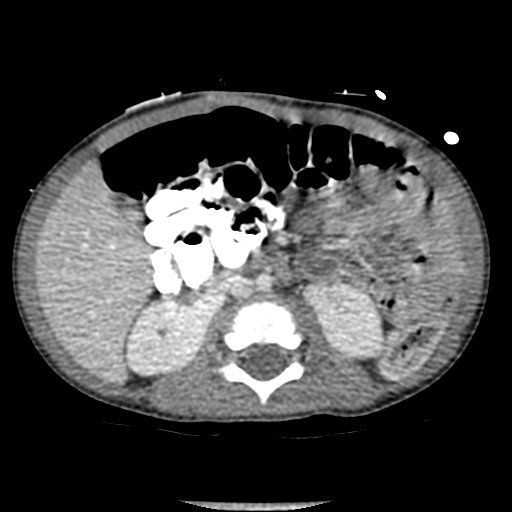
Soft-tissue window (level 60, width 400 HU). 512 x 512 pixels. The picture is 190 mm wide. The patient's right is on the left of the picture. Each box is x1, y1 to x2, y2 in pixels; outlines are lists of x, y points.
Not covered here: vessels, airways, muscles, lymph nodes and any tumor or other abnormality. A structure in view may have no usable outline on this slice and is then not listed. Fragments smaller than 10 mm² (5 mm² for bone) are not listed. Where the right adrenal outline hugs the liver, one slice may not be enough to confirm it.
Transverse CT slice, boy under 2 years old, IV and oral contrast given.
Anatomy:
| Organ or tissue | Where |
|---|---|
| Spinal canal | outline [260, 344, 274, 344, 280, 346, 283, 349, 283, 367, 276, 375, 272, 377, 256, 377, 249, 373, 240, 364, 240, 357, 242, 353, 246, 349] |
| Liver | outline [91, 156, 95, 159, 108, 198, 140, 239, 151, 269, 151, 289, 123, 341, 129, 378, 123, 385, 100, 379, 68, 355, 50, 327, 36, 284, 35, 253, 42, 222, 64, 186]; about 23.3 cm² on this slice |
| Small intestine | outline [322, 122, 348, 126, 386, 140, 414, 156, 431, 175, 453, 215, 461, 250, 463, 279, 451, 315, 395, 326, 359, 283, 331, 278, 285, 281, 259, 267, 225, 272, 188, 291, 158, 293, 145, 236, 147, 201, 160, 190, 202, 172, 241, 163, 250, 166, 272, 193, 281, 194, 306, 165, 310, 129]; about 54.9 cm² on this slice |
| Large intestine | outline [224, 104, 248, 106, 286, 124, 304, 128, 304, 163, 282, 192, 273, 191, 252, 165, 237, 162, 199, 171, 160, 188, 142, 204, 138, 220, 116, 204, 98, 166, 97, 157, 104, 149, 154, 124]; outline [437, 321, 444, 323, 443, 332, 434, 351, 423, 365, 401, 379, 390, 380, 380, 375, 377, 369, 377, 361, 385, 350, 387, 337, 390, 333, 398, 329]; about 21.5 cm² on this slice |
| Right kidney | outline [211, 291, 219, 292, 224, 300, 211, 318, 202, 345, 188, 365, 177, 371, 157, 375, 143, 375, 129, 367, 126, 356, 128, 338, 135, 321, 147, 307, 165, 298, 189, 305]; about 7.4 cm² on this slice |
| Left kidney | outline [335, 283, 358, 288, 371, 300, 379, 315, 382, 332, 382, 350, 377, 356, 343, 355, 327, 342, 316, 313, 304, 296, 303, 290, 311, 284]; about 5.8 cm² on this slice |
| Skeleton | outline [294, 362, 298, 363, 303, 368, 301, 375, 297, 379, 291, 379, 278, 386, 268, 395, 265, 401, 263, 402, 259, 395, 247, 384, 242, 381, 230, 381, 224, 376, 221, 371, 230, 363, 233, 363, 253, 379, 258, 381, 269, 381, 278, 376]; outline [260, 303, 274, 303, 284, 308, 290, 314, 294, 324, 294, 331, 300, 337, 300, 341, 295, 348, 289, 349, 276, 342, 264, 341, 255, 341, 242, 348, 233, 348, 228, 345, 227, 337, 233, 331, 234, 319, 239, 311, 243, 307] |
| Outer skin contour | outline [194, 92, 279, 95, 358, 106, 424, 137, 453, 161, 470, 186, 485, 221, 490, 273, 479, 323, 461, 355, 440, 378, 391, 407, 356, 417, 316, 417, 275, 423, 175, 423, 102, 403, 72, 387, 51, 369, 24, 328, 13, 291, 14, 238, 29, 196, 47, 170, 67, 150, 123, 112, 160, 96] |